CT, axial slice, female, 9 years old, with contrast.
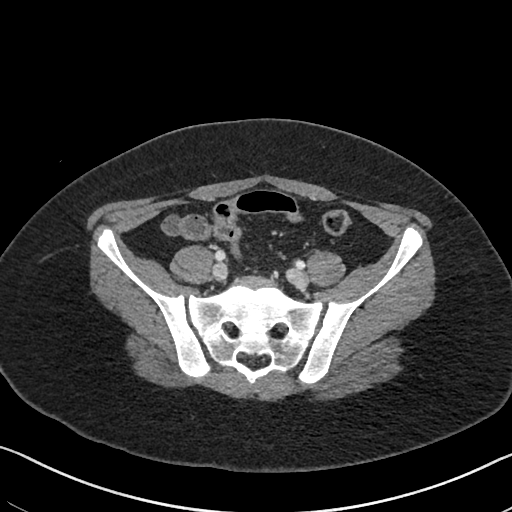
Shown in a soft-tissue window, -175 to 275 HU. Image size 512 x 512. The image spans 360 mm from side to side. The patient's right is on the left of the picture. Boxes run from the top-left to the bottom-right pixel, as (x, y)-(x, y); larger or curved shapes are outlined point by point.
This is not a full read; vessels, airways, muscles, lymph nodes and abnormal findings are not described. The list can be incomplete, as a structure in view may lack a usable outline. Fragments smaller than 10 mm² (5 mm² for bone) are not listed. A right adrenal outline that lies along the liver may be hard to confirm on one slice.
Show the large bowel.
Outline (257, 189) (276, 190) (291, 196) (297, 202) (303, 218) (293, 222) (284, 213) (279, 212) (239, 214) (236, 225) (242, 233) (239, 239) (241, 261) (234, 257) (229, 244) (213, 232) (206, 239) (187, 240) (180, 234) (168, 236) (161, 229) (162, 221) (171, 214) (180, 218) (190, 214) (203, 216) (213, 229) (212, 207) (216, 203) (228, 201) (241, 193); (323, 209)-(351, 236).
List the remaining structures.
- Bone: outline (106, 229) (113, 234) (117, 248) (126, 265) (145, 285) (164, 296) (183, 296) (187, 324) (193, 332) (209, 366) (205, 374) (195, 377) (187, 374) (181, 368) (174, 339) (158, 304) (98, 246) (98, 239); outline (239, 285) (253, 290) (276, 288) (299, 302) (309, 305) (320, 302) (322, 306) (313, 334) (293, 365) (300, 346) (282, 341) (289, 327) (282, 321) (266, 326) (267, 344) (275, 356) (274, 363) (287, 367) (284, 371) (272, 369) (253, 382) (235, 367) (220, 362) (229, 360) (240, 342) (229, 342) (220, 335) (220, 340) (210, 345) (213, 356) (193, 324) (189, 310) (190, 295) (208, 298) with a hole (229, 320) (241, 330) (242, 335) (237, 340) (230, 339) (221, 329) (221, 324) with a hole (255, 349) (259, 353) (269, 353) (272, 361) (267, 367) (252, 372) (238, 363) (235, 356) (241, 350) (252, 352); outline (410, 227) (420, 235) (421, 245) (391, 278) (366, 297) (352, 311) (333, 351) (327, 371) (312, 383) (302, 381) (299, 376) (308, 360) (312, 344) (323, 325) (328, 304) (330, 302) (353, 302) (376, 286) (391, 267) (404, 232)
- Body surface (skin): outline (253, 118) (300, 120) (375, 142) (423, 169) (472, 214) (511, 275) (511, 395) (499, 410) (451, 437) (390, 459) (313, 473) (236, 473) (211, 467) (165, 465) (89, 441) (27, 404) (1, 377) (0, 254) (27, 221) (81, 175) (152, 138) (197, 124)